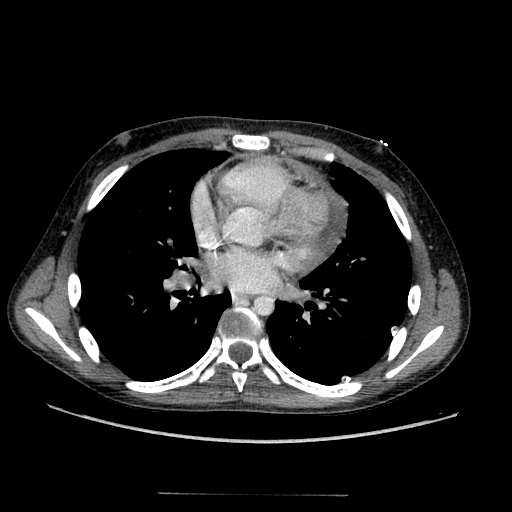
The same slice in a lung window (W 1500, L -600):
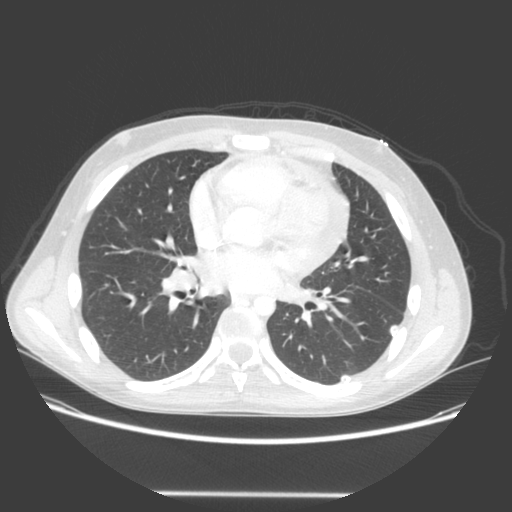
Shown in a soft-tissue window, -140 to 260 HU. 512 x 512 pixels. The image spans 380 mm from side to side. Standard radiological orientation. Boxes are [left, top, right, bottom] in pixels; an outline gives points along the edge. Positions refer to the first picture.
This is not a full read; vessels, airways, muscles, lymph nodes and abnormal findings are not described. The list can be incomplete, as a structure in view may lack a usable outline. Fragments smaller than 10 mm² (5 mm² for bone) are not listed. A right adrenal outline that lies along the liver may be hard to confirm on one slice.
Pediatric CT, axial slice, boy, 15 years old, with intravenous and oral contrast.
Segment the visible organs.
Right lung: outline 189,148 224,152 227,156 203,172 191,188 189,219 197,251 194,255 162,254 176,265 161,281 161,292 168,296 167,306 171,312 184,301 176,295 178,292 184,293 187,304 192,304 196,297 220,294 229,296 229,304 219,315 207,348 194,363 172,375 143,381 125,373 104,354 82,318 78,250 94,209 125,174 153,156 with a hole 169,235 174,241 173,250 156,242 157,239 164,242 with a hole 126,293 130,293 136,299 131,307 129,305 131,300 125,295
Heart: outline 242,154 276,157 297,164 321,182 329,201 327,229 313,259 294,279 271,293 239,288 214,289 206,282 201,269 190,213 192,193 208,171
Vertebral canal: [229, 341, 252, 363]
Esophagus: [232, 292, 249, 301]
Left lung: outline 335,163 366,180 382,198 407,247 411,278 403,318 389,328 391,339 385,350 366,369 351,375 345,373 336,383 327,384 307,379 286,366 272,348 266,323 278,301 299,306 302,310 300,317 309,326 314,311 309,305 316,310 329,307 340,318 343,316 332,305 330,298 335,296 329,294 328,287 318,291 301,285 302,279 323,264 346,239 350,203 332,174 with a hole 361,255 367,259 364,262 357,260 349,268 349,261 with a hole 337,297 346,297 349,301 339,302
Bone: outline 27,308 35,310 49,320 59,338 67,347 79,357 78,361 71,357 49,334 46,333 38,325 26,311; [68, 274, 80, 306]; outline 81,328 84,328 89,332 97,345 97,361 90,357 82,344 79,336 79,331; outline 122,166 126,166 124,171 101,199 94,206 88,209 90,198 96,188 107,176; outline 223,336 253,340 258,346 262,339 267,340 272,353 286,368 310,382 324,386 356,382 360,384 360,387 354,393 341,397 323,397 306,392 284,381 259,347 258,353 261,362 275,373 278,382 276,383 264,374 259,362 242,367 252,356 253,349 240,339 228,347 228,356 237,365 236,368 228,363 217,361 222,353 220,347 217,354 191,383 160,392 141,392 127,386 129,382 156,382 183,372 208,351 215,338 218,338 221,343; [200, 364, 215, 381]; [232, 372, 246, 391]; [233, 135, 268, 149]; outline 237,307 243,307 251,310 259,322 259,327 257,327 246,314 240,311 236,311 235,309; [325, 153, 333, 160]; outline 438,326 442,326 443,329 439,337 432,344 416,354 397,373 391,377 386,376 386,374 389,371 396,368 409,358 418,348 425,336; outline 388,194 398,203 408,221 410,229 409,238 407,238 401,231 392,215 387,200; outline 402,328 406,331 404,342 396,355 391,359 388,359 390,345 394,338 394,333; [408, 286, 420, 314]
Body surface (skin): outline 193,116 294,120 332,126 383,143 405,164 427,193 453,241 469,295 467,334 457,354 436,378 383,405 337,415 151,411 121,405 90,391 48,365 17,338 8,317 12,287 83,165 122,132